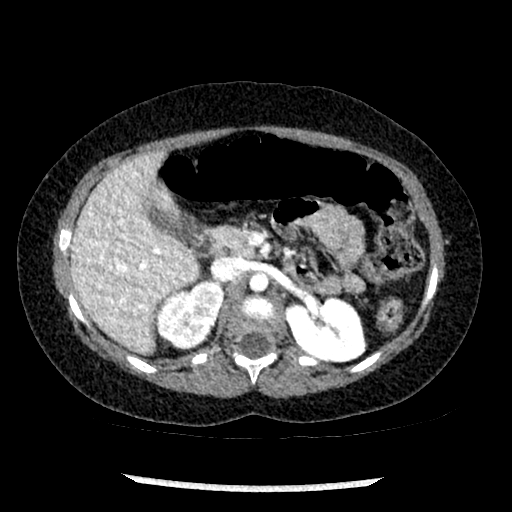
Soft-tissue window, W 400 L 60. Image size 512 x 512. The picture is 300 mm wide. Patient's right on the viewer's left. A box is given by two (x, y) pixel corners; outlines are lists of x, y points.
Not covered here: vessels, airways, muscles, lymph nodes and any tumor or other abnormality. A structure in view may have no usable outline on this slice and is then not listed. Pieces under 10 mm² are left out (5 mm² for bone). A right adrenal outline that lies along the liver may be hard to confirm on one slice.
Transverse CT slice, female, 8 years old, IV contrast given.
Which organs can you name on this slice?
Liver, gallbladder, pancreas, duodenum, small intestine, large intestine, right kidney and left kidney.
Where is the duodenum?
Outline (206, 222) (210, 224) (210, 232) (213, 237) (222, 245) (222, 249) (213, 255) (207, 257) (200, 257) (193, 251) (191, 246) (201, 239) (203, 233) (203, 225); about 2.1 cm² on this slice.
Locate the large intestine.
Outline (257, 131) (350, 150) (389, 166) (413, 204) (413, 239) (425, 254) (425, 265) (419, 271) (394, 281) (375, 283) (366, 279) (358, 266) (363, 256) (377, 247) (374, 237) (377, 226) (360, 205) (342, 207) (328, 199) (311, 196) (192, 204) (173, 196) (162, 183) (158, 169) (169, 155) (182, 153) (193, 159) (198, 151) (212, 144); outline (386, 295) (400, 295) (403, 299) (402, 322) (399, 329) (391, 335) (385, 335) (381, 333) (375, 324) (375, 315) (378, 304) (381, 298); about 62.3 cm² on this slice.
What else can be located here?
Liver: outline (155, 150) (165, 151) (156, 174) (176, 212) (172, 214) (154, 200) (145, 198) (141, 203) (143, 216) (156, 230) (195, 255) (200, 274) (191, 285) (172, 291) (160, 303) (154, 317) (156, 353) (143, 355) (106, 335) (82, 308) (72, 279) (71, 246) (76, 222) (93, 189) (124, 162); about 54.1 cm² on this slice
Gallbladder: outline (147, 199) (152, 201) (168, 213) (174, 216) (185, 218) (196, 224) (200, 230) (200, 237) (196, 241) (187, 245) (155, 227) (148, 221) (144, 214) (142, 204); about 4.4 cm² on this slice
Pancreas: outline (219, 225) (228, 225) (246, 230) (248, 235) (248, 241) (253, 248) (253, 256) (244, 257) (238, 255) (221, 242) (212, 231) (215, 227); about 2.9 cm² on this slice
Small intestine: outline (302, 198) (330, 202) (362, 220) (366, 246) (356, 268) (367, 285) (363, 294) (344, 292) (340, 295) (317, 295) (298, 285) (284, 272) (283, 265) (291, 261) (304, 264) (319, 277) (340, 271) (331, 253) (311, 234) (304, 232) (293, 243) (287, 244) (270, 225) (270, 212) (277, 202); about 20.7 cm² on this slice
Right kidney: outline (204, 279) (217, 282) (223, 290) (224, 297) (217, 317) (208, 337) (203, 342) (189, 349) (178, 349) (158, 333) (156, 328) (158, 311) (171, 294) (176, 291) (187, 292); about 11.5 cm² on this slice
Left kidney: outline (332, 297) (346, 301) (356, 309) (360, 317) (365, 351) (350, 361) (325, 361) (307, 353) (294, 339) (286, 318) (287, 306) (296, 303) (306, 308) (315, 321) (321, 322) (323, 302) (326, 298); about 12.9 cm² on this slice
Skeleton: (59, 229)-(71, 250); (69, 294)-(85, 321); (127, 356)-(155, 372); (192, 353)-(206, 364); outline (235, 353) (245, 356) (251, 360) (261, 358) (270, 353) (274, 353) (276, 356) (272, 362) (259, 370) (255, 381) (252, 382) (248, 370) (245, 367) (239, 365) (235, 361); outline (253, 298) (261, 298) (270, 303) (272, 306) (272, 315) (266, 318) (262, 318) (259, 314) (256, 317) (253, 314) (249, 315) (246, 313) (243, 310) (244, 302) (248, 299); (299, 356)-(316, 365); (351, 353)-(379, 371); (426, 267)-(437, 300)
Outer skin contour: outline (231, 81) (320, 86) (356, 98) (418, 137) (448, 169) (467, 196) (477, 221) (482, 252) (476, 308) (461, 343) (448, 362) (408, 398) (376, 411) (319, 423) (297, 424) (248, 416) (209, 427) (165, 425) (123, 415) (96, 403) (62, 375) (38, 343) (20, 296) (16, 253) (24, 213) (44, 176) (80, 138) (115, 114) (186, 86)